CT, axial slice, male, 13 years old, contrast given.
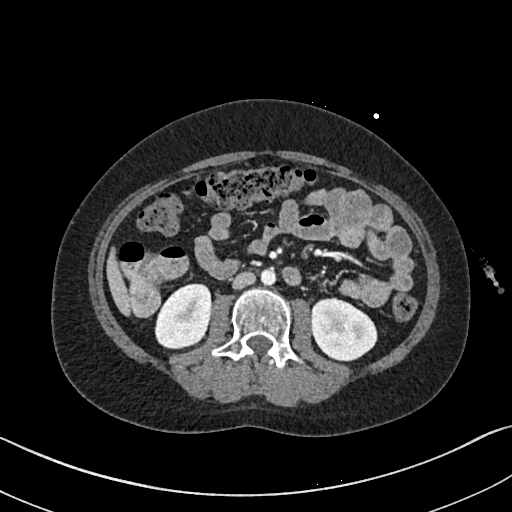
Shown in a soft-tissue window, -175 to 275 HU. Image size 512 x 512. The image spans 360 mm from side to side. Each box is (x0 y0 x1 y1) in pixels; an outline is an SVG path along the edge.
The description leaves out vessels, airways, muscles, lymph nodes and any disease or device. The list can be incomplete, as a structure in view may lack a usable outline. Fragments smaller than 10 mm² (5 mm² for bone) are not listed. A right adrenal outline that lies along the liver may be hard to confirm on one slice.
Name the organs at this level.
Liver, small intestine, large intestine, right kidney and left kidney.
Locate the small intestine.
Outline M219 212L228 213L230 215V224L228 229L229 236L221 240L212 239L211 245L213 251L216 257L222 261L227 259H235L240 263L237 270L233 274L222 279L214 277L204 269L194 253V238L196 236L206 235L208 233L212 227V223L210 221L211 216Z; outline M339 187L349 192L361 189L374 205H388L393 225L405 230L412 242L408 254L414 263L410 274L412 286L406 291L393 287L387 301L380 306L370 307L359 298L337 291L346 277L356 278L365 274L387 282L395 272L393 260L390 257L385 261L374 258L365 239L356 248H350L335 235L320 241L280 232L268 242L263 255L246 251L249 243L262 238L266 222L278 224V215L285 200L292 198L296 201L300 218L314 212L328 219L329 214L323 205H306L304 199L315 190L325 188L330 191Z; (282 266 301 286).
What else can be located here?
Liver: outline M112 246L115 250L117 266L127 291L129 302L128 315H125L116 305L108 284L107 259L109 251Z
Large intestine: outline M129 240L138 241L148 251H158L171 244L180 245L187 250L189 255L187 270L161 285V304L147 318L134 315L129 296L130 283L118 262L119 245Z; outline M285 164L316 167L319 171L316 183L312 186L304 184L286 198L275 199L268 204L262 200L256 201L244 210H220L195 199H183L181 227L169 237L158 231H140L135 225L136 214L151 203L159 191L180 192L192 184L196 177L204 178L214 171L229 172L233 169L248 170Z; (392 292 417 322)
Right kidney: outline M192 284H202L209 291L211 311L205 333L197 342L191 345L165 347L156 337L155 326L158 314L163 304L172 294L183 286Z
Left kidney: outline M328 298L350 304L371 320L376 332V340L367 351L358 357L350 360L334 359L327 355L316 341L312 328V308L319 301Z
Bones: outline M252 290H266L280 297L285 303L289 311L288 343L297 359L288 358L281 367H278L268 353L273 342L261 333L251 335L246 340V345L253 352L251 354H246L238 359H233L228 355L212 354L213 350L225 345L233 337L232 316L236 302L244 293Z
Skin surface: outline M258 98L309 104L367 128L427 181L457 228L469 264V323L465 345L455 369L440 391L426 404L397 421L327 437L290 435L259 427H236L205 433L159 431L124 421L98 408L76 390L60 365L51 323L54 270L62 238L86 195L119 158L163 126L212 106Z